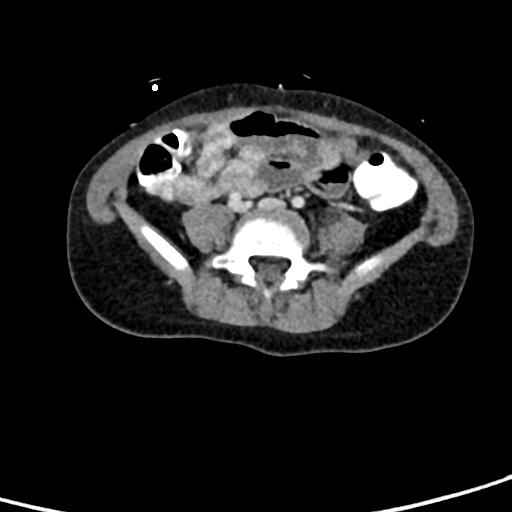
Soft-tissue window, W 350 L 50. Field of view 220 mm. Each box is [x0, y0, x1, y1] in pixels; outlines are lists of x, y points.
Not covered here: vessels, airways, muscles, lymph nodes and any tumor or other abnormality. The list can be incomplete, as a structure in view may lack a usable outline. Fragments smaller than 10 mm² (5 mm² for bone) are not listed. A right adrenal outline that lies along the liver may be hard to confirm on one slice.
Pediatric CT, axial slice, 4 y, female, contrast given.
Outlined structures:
The small bowel is at outline 260,110 357,138 369,153 352,171 351,190 339,199 325,199 304,185 295,184 254,197 244,197 234,190 203,205 189,205 149,194 141,187 136,173 139,154 159,134 184,126 228,121 with a hole 197,139 203,143 202,152 196,160 198,172 183,174 180,162 190,154 191,144 with a hole 232,144 240,148 239,153 229,160 213,183 211,177 225,161 223,151. The large bowel is at [330, 201, 360, 210]; outline 376,150 386,152 417,181 417,190 412,198 396,207 381,212 376,212 370,207 357,193 353,183 353,175 356,168 370,153. Bone: outline 145,226 164,239 185,260 186,265 183,268 177,268 156,249 142,232 142,228; outline 256,220 273,222 285,227 300,247 302,259 310,265 319,265 322,268 311,269 303,279 296,281 296,287 282,289 281,285 286,278 285,274 292,264 288,257 274,254 250,255 247,261 254,273 254,285 243,282 242,274 234,273 223,265 214,266 212,263 214,259 229,252 241,229 247,223; [358, 259, 378, 270]. The body surface (skin) is at outline 226,82 313,88 344,96 394,120 418,136 445,161 463,185 471,204 473,251 459,298 436,327 407,343 375,351 272,355 220,341 133,335 105,323 86,306 72,281 66,253 68,204 78,175 105,144 131,124 171,100.